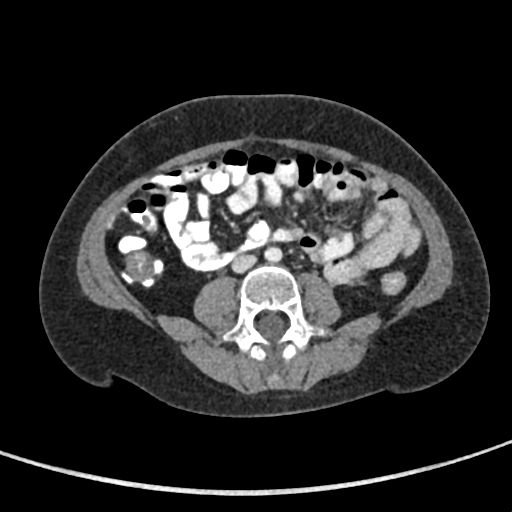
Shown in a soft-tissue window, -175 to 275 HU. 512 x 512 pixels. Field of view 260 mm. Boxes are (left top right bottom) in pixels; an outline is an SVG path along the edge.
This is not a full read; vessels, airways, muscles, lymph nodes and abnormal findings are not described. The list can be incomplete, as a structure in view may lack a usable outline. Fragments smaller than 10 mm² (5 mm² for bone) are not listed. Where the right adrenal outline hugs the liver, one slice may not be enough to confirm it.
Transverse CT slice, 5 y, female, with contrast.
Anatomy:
[{"structure": "large bowel", "location": ["(117 235 163 286)", "(140 183 167 210)", "(380 270 406 295)"]},
{"structure": "small bowel", "location": ["outline M136 195L142 196L147 199V206L155 214L158 220L159 229L154 235L150 237H148L144 233L142 228L136 221L124 213L122 210V205L128 199Z", "outline M232 148L265 153L275 158L310 152L369 170L405 199L421 228V242L408 257L400 254L389 264L370 269L364 279L350 284L330 285L323 275V266L314 262L295 240L269 241L241 251L213 270L193 269L182 261L180 250L164 221L169 193L161 183L150 179L175 167L220 158Z with a hole M257 180L263 183V200L270 208L283 203L280 185L284 184L288 188H296L292 194L296 203H303L315 188L329 202L355 201L364 196L363 187L371 189L376 196V209L362 221L358 231L325 223L322 231L328 237L324 241L317 232H305L299 227L290 230L280 227L271 231L263 219H258L246 230V240L241 245L220 252L209 235V196L233 186L236 190L226 199V204L233 213L240 215L258 202Z"]},
{"structure": "bone", "location": ["outline M263 267L285 270L297 285L303 319L312 328L310 331L312 333L306 343L300 348L290 339L281 341L291 325L287 313L281 309L266 307L257 312L252 320L254 329L266 343L255 341L248 349L243 350L235 341L224 340V335L238 323L241 289L245 278L251 272Z", "(250 346 265 359)", "(283 344 295 359)"]},
{"structure": "body surface (skin)", "location": ["outline M229 94H298L333 100L361 110L406 140L446 183L477 236L489 281V311L485 328L471 355L456 371L434 385L413 392L377 394L289 415L222 417L172 407L128 384L85 381L62 362L44 329L39 283L48 241L68 200L102 154L139 123L188 100Z"]}]